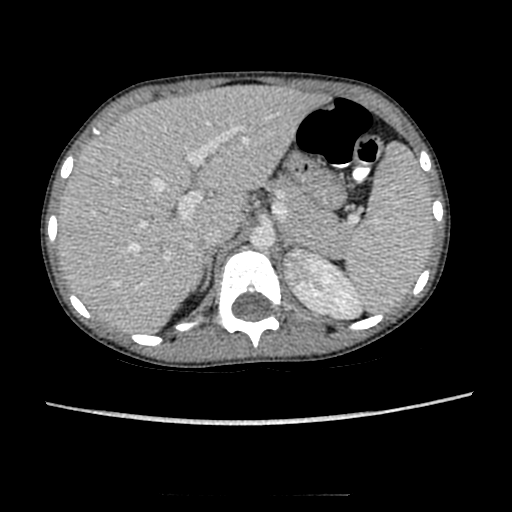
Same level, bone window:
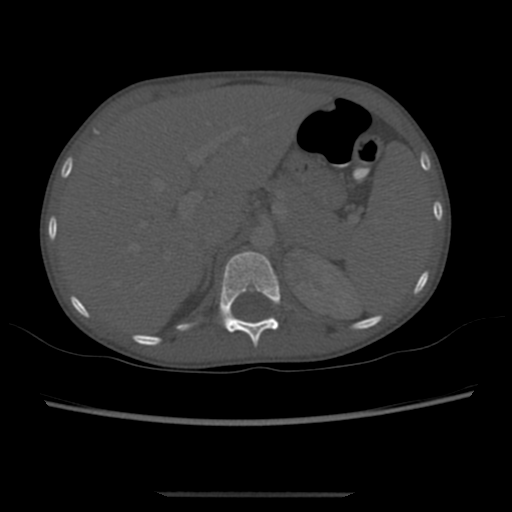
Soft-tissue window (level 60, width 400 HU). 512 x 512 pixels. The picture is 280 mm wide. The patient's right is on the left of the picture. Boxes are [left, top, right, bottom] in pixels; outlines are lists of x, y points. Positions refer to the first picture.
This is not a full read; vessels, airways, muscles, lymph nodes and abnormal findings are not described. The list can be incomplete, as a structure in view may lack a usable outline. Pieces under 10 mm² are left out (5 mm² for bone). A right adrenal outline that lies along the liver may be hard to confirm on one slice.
Pediatric CT, axial slice, 8-year-old male, with intravenous and oral contrast.
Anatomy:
[{"structure": "spinal canal", "location": ["[232, 293, 271, 322]"]},
{"structure": "liver", "location": ["outline 235,85 278,86 328,95 329,99 299,122 288,146 249,198 234,233 207,256 197,274 194,289 173,315 151,333 121,329 100,315 81,296 62,261 60,208 78,156 93,137 131,108 165,97"]},
{"structure": "spleen", "location": ["outline 392,142 400,142 408,148 425,176 430,200 431,234 423,263 407,293 391,309 373,313 364,305 343,262 350,232 365,216 376,169"]},
{"structure": "stomach", "location": ["outline 292,151 296,151 315,160 335,173 342,180 347,191 347,199 340,208 329,209 316,203 300,187 284,164 286,156"]},
{"structure": "pancreas", "location": ["outline 281,174 288,176 314,204 336,214 341,219 345,227 346,238 340,258 331,258 304,247 287,244 282,240 279,228 286,216 287,205 283,195 273,186 274,180"]},
{"structure": "large intestine", "location": ["outline 337,97 361,105 387,122 394,132 379,155 371,177 363,183 353,181 344,172 301,151 295,145 300,125"]},
{"structure": "right adrenal gland", "location": ["[196, 255, 213, 292]"]},
{"structure": "left kidney", "location": ["outline 293,249 305,250 322,256 339,268 347,276 361,300 363,307 361,314 352,319 337,319 319,313 300,301 287,286 282,274 283,257"]},
{"structure": "skeleton", "location": ["[48, 216, 57, 240]", "[61, 156, 73, 177]", "[70, 295, 89, 317]", "[132, 334, 161, 346]", "[176, 323, 192, 331]", "outline 241,252 262,252 277,277 280,290 278,303 274,303 254,288 240,293 231,305 231,313 235,318 257,322 273,317 278,322 276,329 268,328 260,334 256,346 245,332 240,330 230,332 226,329 219,308 220,283 224,267 232,256", "[351, 315, 381, 329]", "[413, 271, 428, 294]", "[419, 151, 430, 170]", "[432, 201, 442, 220]"]},
{"structure": "outer skin contour", "location": ["outline 228,71 307,72 365,82 395,100 429,142 441,168 449,202 447,254 439,280 428,299 405,322 383,337 350,353 319,361 248,363 181,371 133,359 110,349 79,328 60,305 44,264 40,224 50,176 67,143 102,103 133,84 170,76"]}]